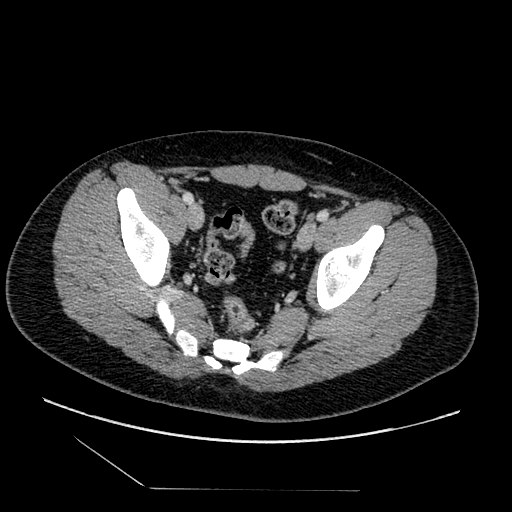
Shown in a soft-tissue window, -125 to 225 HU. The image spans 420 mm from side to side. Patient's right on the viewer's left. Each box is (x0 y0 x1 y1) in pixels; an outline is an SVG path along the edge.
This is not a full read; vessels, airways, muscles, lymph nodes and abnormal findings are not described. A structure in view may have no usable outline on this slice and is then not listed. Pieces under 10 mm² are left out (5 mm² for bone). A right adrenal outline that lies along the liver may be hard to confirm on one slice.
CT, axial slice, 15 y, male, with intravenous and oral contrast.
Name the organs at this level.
Large intestine and rectum.
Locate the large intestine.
Outline M230 206H237L242 210L246 223L255 230V238L249 247V254L243 259L238 250L239 239L231 241L222 238L218 241L219 246L235 259L232 269L235 281L231 286H213L203 277L202 259L206 232L210 218Z; (260 201 296 234); (272 258 286 272); (277 240 286 253).
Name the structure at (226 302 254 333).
Rectum.
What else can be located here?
- Bones: outline M124 188L132 190L143 214L162 232L169 244L164 273L155 285L146 283L140 277L124 247L117 203V196Z; outline M160 300H163L167 304L168 309L174 319L173 329L171 333L168 331L158 312L157 305Z; (177 330 197 355); (204 356 221 369); outline M218 339L233 340L246 344L249 347V350L245 359L249 362L257 363L266 354L271 352H280L281 357L274 366V370L252 367L240 374H237L233 371L232 368L239 365V361L224 359L214 353L213 343Z; outline M373 225H379L383 229L384 235L373 255L367 275L345 301L334 308L324 309L319 304L316 293L317 272L321 260L333 249L355 243Z
- Skin surface: outline M200 130L268 132L330 144L381 166L425 197L462 240L475 273L479 297L477 330L465 357L442 375L373 407L315 421L263 424L171 407L121 393L74 371L35 347L22 335L10 316L4 296V279L18 236L37 205L67 174L102 152L139 140Z